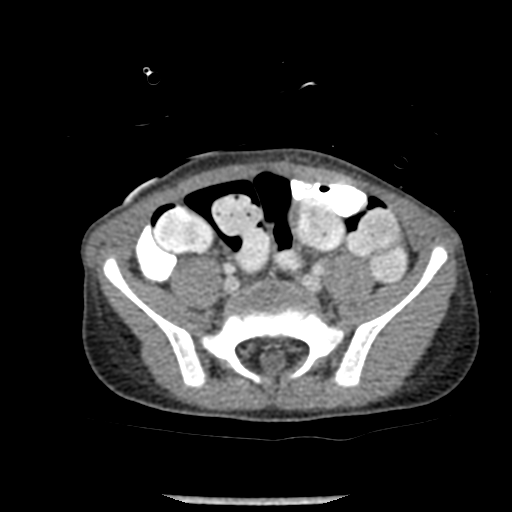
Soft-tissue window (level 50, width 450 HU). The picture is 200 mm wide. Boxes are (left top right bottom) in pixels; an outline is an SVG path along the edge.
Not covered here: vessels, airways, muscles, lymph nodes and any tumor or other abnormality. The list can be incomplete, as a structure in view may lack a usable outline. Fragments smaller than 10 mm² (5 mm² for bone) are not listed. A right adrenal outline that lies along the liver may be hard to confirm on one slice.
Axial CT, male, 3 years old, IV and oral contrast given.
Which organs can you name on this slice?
Large intestine and small intestine.
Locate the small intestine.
Outline M293 178L354 186L366 195V203L362 208L348 215L342 216L328 204L320 200L310 197L296 199L293 195Z.
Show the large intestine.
Outline M263 168L289 176L295 200H316L342 217L363 209L369 192L379 196L394 212L405 239L409 256L405 275L392 284L379 283L373 278L367 259L354 256L343 245L328 252L304 247L301 254L307 266L294 273L278 271L271 257L262 272L250 275L235 265L214 237L210 248L202 253L170 251L177 261L166 280L155 281L144 275L136 244L143 228L150 222L148 215L155 206L197 186L229 177L251 176Z.
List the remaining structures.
- Skeleton: outline M110 258L115 260L119 272L127 286L144 304L189 334L199 365L204 374V381L201 385L192 386L184 382L178 359L165 332L106 276L104 273V265Z; outline M288 309L304 312L306 315L314 314L329 328L343 333L326 355L318 357L306 371L296 377L292 375L306 361L310 350L308 344L299 338L283 334L256 335L240 341L235 346L234 352L239 362L259 378L257 382L236 371L225 359L216 356L203 344V338L217 335L230 316L235 315L243 319L253 313L275 315Z; outline M436 247L444 249L446 253L445 261L424 287L376 334L363 361L358 382L355 385H340L335 380L336 373L358 327L389 311L409 294L422 278L432 252Z
- Outer skin contour: outline M279 148L321 152L358 166L430 207L456 232L475 292L479 340L465 376L439 399L414 408L372 415L301 423H253L181 415L136 403L111 390L92 369L81 332V251L91 226L137 187L190 158L217 150Z